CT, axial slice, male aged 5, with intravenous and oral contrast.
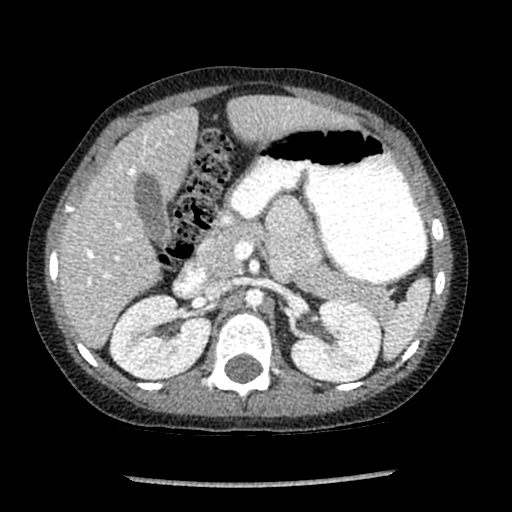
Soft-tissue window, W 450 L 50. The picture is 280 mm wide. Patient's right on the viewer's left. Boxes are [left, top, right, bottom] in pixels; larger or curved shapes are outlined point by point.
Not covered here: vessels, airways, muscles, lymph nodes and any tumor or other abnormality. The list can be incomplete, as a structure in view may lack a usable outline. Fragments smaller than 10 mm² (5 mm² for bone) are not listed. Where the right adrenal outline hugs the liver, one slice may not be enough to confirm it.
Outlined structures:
| Structure | Location |
|---|---|
| Liver | outline 186,106 197,111 196,138 189,161 171,196 166,197 159,174 149,167 135,171 128,187 133,213 154,250 159,278 127,302 104,343 99,348 91,347 74,329 64,306 60,281 64,231 117,145 143,123; outline 242,96 297,98 340,112 359,123 361,127 344,125 293,127 259,143 249,143 237,134 228,109 232,99 |
| Right kidney | outline 157,294 168,295 175,300 177,315 171,324 175,328 192,318 202,317 209,321 210,332 201,354 188,369 166,378 144,379 117,364 110,352 110,339 115,325 127,309 139,300 |
| Gallbladder | [131, 169, 170, 244] |
| Large intestine | outline 209,126 221,126 230,138 230,180 214,220 190,256 177,270 163,271 159,252 171,240 172,203 190,171 201,134 |
| Duodenum | outline 205,239 208,239 210,241 204,259 204,267 206,271 205,284 203,288 191,298 177,297 172,291 172,282 180,269 190,259 200,243; [218, 209, 235, 227] |
| Pancreas | outline 240,222 254,222 259,224 265,233 264,241 262,244 244,239 237,241 233,245 231,252 241,264 239,270 233,275 225,278 214,278 209,274 206,267 206,256 209,247 218,235 230,226; outline 316,265 323,265 340,276 359,284 385,290 391,297 394,305 387,321 384,323 370,307 359,300 349,297 322,297 303,290 298,284 299,275 304,270 |
| Stomach | outline 310,128 363,130 378,138 394,157 416,200 427,233 423,260 404,278 388,285 374,285 338,272 320,244 312,215 299,187 276,195 266,210 251,220 236,216 228,207 225,201 228,190 264,144 288,132 |
| Spinal canal | [226, 356, 260, 382] |
| Small intestine | outline 284,195 292,195 305,209 322,254 319,262 305,266 285,284 277,281 270,270 266,228 266,217 272,203 276,198 |
| Left kidney | outline 334,299 361,304 375,316 381,329 379,351 372,367 365,375 352,381 327,382 312,377 295,364 291,354 293,344 301,339 314,338 330,345 333,342 334,336 319,318 319,309 322,304 |
| Spleen | outline 421,277 427,278 430,284 429,298 424,315 407,345 395,357 387,360 383,355 383,342 388,323 398,305 406,297 412,283 |
| Bones | [49, 253, 58, 278]; [66, 206, 73, 211]; [78, 344, 97, 365]; [138, 383, 161, 390]; outline 239,314 248,314 262,321 267,328 271,346 270,364 266,373 268,377 267,387 263,390 250,389 243,395 234,389 220,389 215,384 212,384 210,388 209,385 202,382 212,374 217,360 215,356 216,346 222,328 229,320 with a hole 244,351 256,358 264,370 250,382 239,384 228,378 223,367 231,357; [338, 382, 361, 390]; [402, 340, 418, 360]; [432, 219, 443, 239]; [435, 272, 444, 293] |
| Skin surface | outline 211,66 300,68 334,76 367,90 409,122 447,186 461,218 467,244 467,288 461,322 451,348 434,374 394,411 370,421 313,433 210,433 139,427 114,419 90,404 68,381 46,349 32,316 26,279 30,229 46,190 93,122 110,105 161,78 |